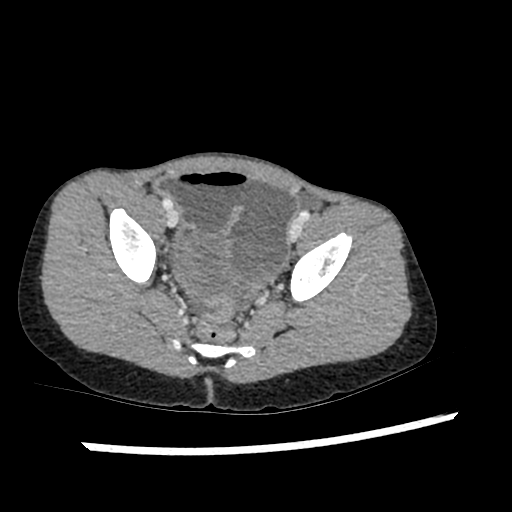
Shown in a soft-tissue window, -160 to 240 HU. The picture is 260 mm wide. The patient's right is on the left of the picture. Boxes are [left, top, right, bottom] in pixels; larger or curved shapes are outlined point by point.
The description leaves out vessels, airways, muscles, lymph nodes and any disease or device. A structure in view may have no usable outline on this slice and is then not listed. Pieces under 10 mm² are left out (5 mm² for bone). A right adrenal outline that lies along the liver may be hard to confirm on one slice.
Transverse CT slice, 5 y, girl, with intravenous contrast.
Anatomy:
Small intestine: outline 193,170 238,171 273,182 294,193 305,192 322,201 320,209 303,210 295,216 287,233 290,254 285,267 250,305 239,311 230,296 222,291 230,262 230,247 223,237 190,228 180,241 177,252 179,270 188,287 199,297 188,297 170,270 170,250 181,216 172,200 157,192 152,182 163,174
Urinary bladder: outline 192,229 205,236 221,238 228,247 228,266 224,284 219,290 211,294 201,294 192,289 180,268 179,251 182,240 186,233
Large intestine: [194, 292, 235, 321]
Rectum: [196, 320, 236, 344]
Bones: [109, 208, 155, 282]; [174, 340, 179, 347]; outline 195,344 207,344 227,348 239,348 250,346 253,348 254,353 249,357 244,356 238,351 229,351 217,356 207,356 203,355 192,346; [226, 359, 235, 367]; outline 342,232 351,237 351,245 339,271 315,295 301,301 295,299 290,288 295,265 308,252
Skin surface: outline 200,152 226,152 267,160 314,184 373,200 388,209 407,236 433,301 436,330 428,353 395,377 368,389 303,409 272,409 250,414 220,409 153,408 125,403 85,387 45,356 31,342 22,326 18,287 32,230 48,198 62,184 88,170 140,168